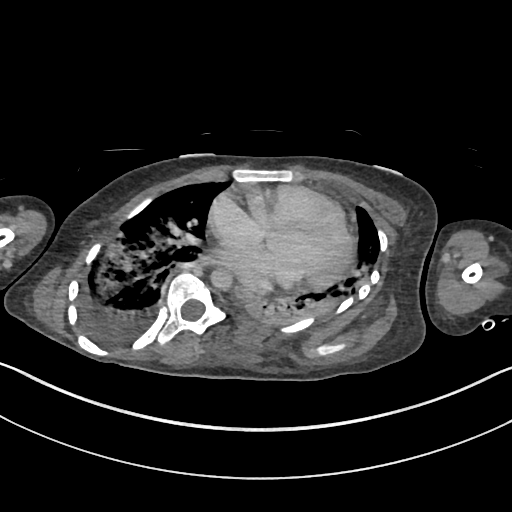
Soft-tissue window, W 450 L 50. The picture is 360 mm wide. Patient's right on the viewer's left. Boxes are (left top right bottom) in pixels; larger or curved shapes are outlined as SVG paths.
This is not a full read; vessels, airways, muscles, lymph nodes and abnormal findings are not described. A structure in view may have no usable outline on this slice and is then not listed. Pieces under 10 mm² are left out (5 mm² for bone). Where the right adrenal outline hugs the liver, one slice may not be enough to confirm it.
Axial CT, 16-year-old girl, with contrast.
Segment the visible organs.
Right lung: outline M139 281L144 282L139 292L140 294H143L148 289H151L157 291V298L148 305H143L140 307L125 306V300L122 296H119V294L125 288H133L134 285Z; outline M221 182L225 183L226 187L211 200L201 236H198L194 230L199 223L196 217H192L180 224V221L172 215H168L165 218L160 217L158 224L162 228H159L156 224L151 225L149 230L144 233L146 236L144 239L132 241L122 230L123 224L138 215L157 198L173 190L194 184H217Z; (173 248 190 260)
Spinal canal: (182 300 204 320)
Heart: outline M238 183L291 184L320 192L343 204L356 220L353 269L322 291L290 297L262 295L243 285L214 262L206 241V227L214 200L226 188Z
Esophagus: (234 286 255 303)
Left lung: (356 208 379 261)
Skeleton: (0 227 14 247); (68 305 76 324); (69 281 78 300); outline M80 336L85 337L106 353L104 355H100L84 349L78 342V338Z; (86 244 99 263); outline M147 199H149L150 201L142 209L128 217L135 208Z; outline M184 273L195 276L203 283L209 291L212 304L223 312L225 316L223 319L207 326L199 334L191 329H181L163 343H160L157 334L152 341L142 348L134 349V343L150 328L163 307L167 310V316L157 333L159 334L163 330V333L167 335L178 327L179 324L176 319L166 325L170 317V309L167 302L170 285L174 279Z with a hole M190 297L203 302L206 307L203 315L195 322L184 320L180 315L181 305Z; (234 170 291 181); outline M308 318H312L313 321L308 326L300 330L292 332H286L282 330L283 328L291 326L303 319Z; (318 345 343 354); (337 298 352 312); (359 284 369 298); (371 271 379 283); (378 231 387 250); (461 263 482 283)
Outer skin contour: outline M201 153L321 156L382 166L419 184L431 197L437 216L444 224L476 218L510 228V315L506 312L490 313L483 318L478 329L461 335L430 327L418 348L409 356L368 373L319 381H252L175 377L97 363L33 330L6 309L1 300L6 290L0 292L2 196H32L62 218L127 172L154 162Z